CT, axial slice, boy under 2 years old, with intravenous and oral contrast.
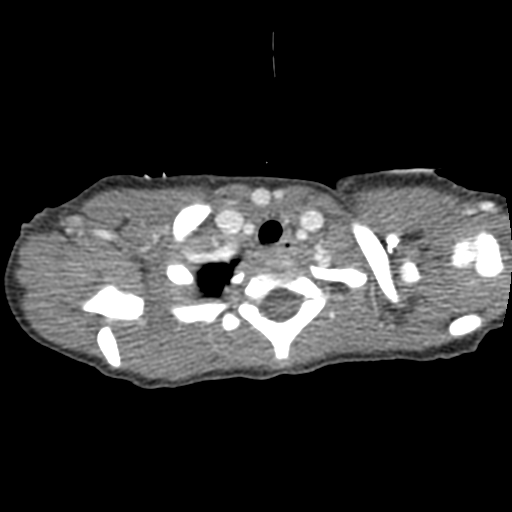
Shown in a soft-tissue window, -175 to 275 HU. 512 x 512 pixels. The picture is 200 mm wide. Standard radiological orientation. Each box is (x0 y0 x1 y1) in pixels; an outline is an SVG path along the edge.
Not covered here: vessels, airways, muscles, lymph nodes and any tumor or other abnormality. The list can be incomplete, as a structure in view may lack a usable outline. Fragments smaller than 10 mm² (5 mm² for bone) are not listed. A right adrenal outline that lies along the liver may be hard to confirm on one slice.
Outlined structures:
[{"structure": "vertebral canal", "location": ["(263 289 298 321)"]},
{"structure": "right lung", "location": ["(200 264 231 295)"], "area": "area 1.2 cm²"},
{"structure": "esophagus", "location": ["(280 233 298 257)"]},
{"structure": "bone", "location": ["(83 285 143 320)", "(97 326 120 366)", "(166 264 192 284)", "(172 303 226 322)", "outline M194 204L207 205L209 207L207 215L181 241H178L176 240L173 233L174 220L176 216L185 207Z", "(222 314 239 330)", "outline M260 274H269L275 279L289 281L304 276L326 296L323 307L289 344L286 358L278 359L275 356L272 343L240 314L238 308L246 302L255 306L265 318L274 322H284L298 312L306 298L303 294L281 285L273 287L259 299L250 297L246 294L245 289L250 280Z", "(310 266 366 287)", "outline M354 224L368 228L383 248L387 256L390 277L397 295V301L391 300L380 287L373 270L356 239L353 231Z", "(401 261 419 282)", "(449 315 481 335)", "(452 235 503 276)"]},
{"structure": "body surface (skin)", "location": ["outline M402 168L435 172L464 186L492 194L510 207L507 211L511 229V282L506 304L510 308L482 341L459 355L422 361L353 362L270 378L223 379L170 388H147L109 376L39 343L21 327L1 297V266L26 223L38 213L104 178L210 173L331 181L363 172Z"]}]